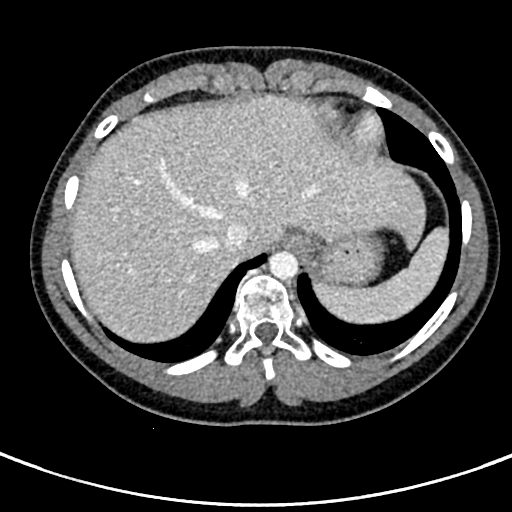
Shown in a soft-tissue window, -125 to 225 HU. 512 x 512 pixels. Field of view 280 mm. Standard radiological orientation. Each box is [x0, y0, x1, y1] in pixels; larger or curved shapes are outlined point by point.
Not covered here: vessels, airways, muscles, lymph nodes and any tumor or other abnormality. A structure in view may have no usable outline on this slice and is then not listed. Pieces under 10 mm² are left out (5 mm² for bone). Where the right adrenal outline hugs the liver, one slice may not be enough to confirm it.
Axial CT, boy, 13 years old, with contrast.
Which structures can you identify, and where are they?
| Structure | Location |
|---|---|
| Spinal canal | [255, 322, 277, 341] |
| Right lung | outline 262,255 264,258 258,265 247,267 244,270 237,282 233,301 223,326 215,338 198,353 175,361 161,361 139,355 122,346 116,340 115,337 139,346 165,344 177,340 198,323 228,277 241,264 |
| Left lung | outline 381,108 421,133 443,161 459,202 459,259 447,293 414,333 376,353 350,353 331,345 317,333 298,295 299,278 303,274 307,277 321,307 341,322 353,326 388,324 404,318 429,297 440,280 450,250 450,210 446,197 427,171 392,157 379,113 |
| Heart | outline 327,96 358,100 375,110 381,120 384,134 384,149 378,157 359,156 332,138 321,123 314,107 318,98 |
| Esophagus | [281, 229, 308, 253] |
| Liver | outline 265,95 305,105 325,134 340,148 357,158 385,160 415,181 426,207 425,226 415,249 412,252 401,235 388,227 327,241 308,229 289,226 275,243 242,258 230,269 204,310 182,334 149,343 129,341 115,334 89,307 78,283 72,256 74,210 86,168 95,151 113,132 143,114 174,107 229,104 |
| Spleen | outline 438,226 445,227 448,233 441,270 425,297 403,315 384,322 353,323 336,316 317,296 314,288 317,283 364,288 387,280 410,263 423,240 |
| Stomach | outline 374,233 381,236 384,253 380,271 373,279 360,285 343,285 326,281 317,275 312,261 323,244 331,244 355,236 |
| Bones | outline 64,261 68,263 71,269 79,298 83,307 83,311 79,309 72,299 65,283 62,274 62,264; [65, 177, 77, 207]; [95, 116, 116, 137]; outline 207,352 212,352 214,354 214,357 212,360 202,367 183,374 173,374 169,372 169,369 171,367 191,360; outline 256,276 267,276 284,288 292,313 289,329 309,350 310,354 307,358 300,359 289,349 274,344 278,326 273,321 264,320 254,328 260,344 250,348 237,364 231,364 226,360 227,352 242,333 238,320 237,296 241,287; [264, 359, 273, 378]; outline 316,342 319,342 334,352 343,356 348,360 349,363 344,367 337,367 327,363 317,354 314,348 314,344; [364, 88, 390, 107]; outline 451,294 455,295 455,300 451,309 442,322 419,345 408,353 401,356 399,355; outline 433,132 442,136 448,143 453,155 453,159 450,162 445,160 432,144 430,140 430,134; [462, 202, 471, 240] |
| Skin surface | outline 232,44 318,48 368,60 394,72 418,90 445,119 473,157 489,189 499,226 499,269 491,298 479,322 463,346 438,373 406,397 368,415 327,425 238,424 229,427 200,425 157,415 129,403 89,373 58,340 36,298 30,275 30,234 36,209 58,157 92,105 115,80 147,60 180,50 |